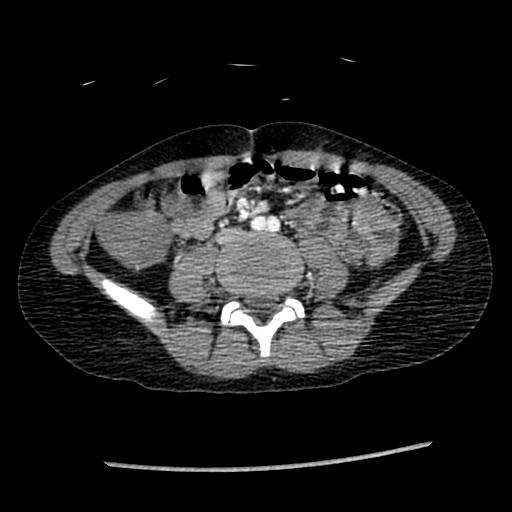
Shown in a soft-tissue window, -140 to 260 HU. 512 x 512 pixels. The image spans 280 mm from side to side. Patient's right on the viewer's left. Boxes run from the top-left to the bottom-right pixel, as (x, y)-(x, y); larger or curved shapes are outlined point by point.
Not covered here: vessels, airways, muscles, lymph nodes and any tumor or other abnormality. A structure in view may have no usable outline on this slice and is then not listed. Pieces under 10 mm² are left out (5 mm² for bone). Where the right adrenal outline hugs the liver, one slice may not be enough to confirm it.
Transverse CT slice, boy aged 10, contrast-enhanced.
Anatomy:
[{"structure": "large intestine", "location": ["outline (143, 191) (151, 194) (157, 212) (163, 217) (172, 233) (173, 241) (162, 261) (141, 269) (129, 269) (104, 252) (95, 236) (94, 225) (98, 219) (111, 211) (131, 210) (136, 196)", "(364, 234)-(399, 267)"]},
{"structure": "small intestine", "location": ["outline (245, 153) (368, 176) (383, 189) (387, 200) (400, 209) (403, 222) (397, 231) (375, 236) (367, 244) (361, 263) (350, 266) (322, 235) (296, 232) (286, 223) (284, 212) (294, 205) (289, 187) (253, 183) (229, 200) (228, 209) (215, 222) (206, 240) (191, 242) (177, 236) (160, 207) (162, 183) (186, 172) (221, 169)"]},
{"structure": "skeleton", "location": ["outline (108, 282) (122, 287) (144, 300) (149, 304) (151, 308) (151, 315) (149, 317) (139, 316) (122, 305) (107, 292) (105, 284)", "outline (289, 298) (294, 299) (301, 304) (304, 315) (301, 317) (297, 315) (294, 319) (283, 322) (275, 330) (270, 340) (269, 354) (267, 356) (261, 355) (259, 341) (245, 326) (242, 324) (232, 324) (229, 320) (226, 324) (222, 322) (221, 315) (223, 308) (228, 303) (234, 301) (239, 305) (236, 308) (244, 314) (250, 316) (257, 326) (266, 326) (273, 317) (286, 306) (285, 302)"]},
{"structure": "outer skin contour", "location": ["outline (287, 121) (315, 124) (370, 144) (444, 180) (468, 201) (489, 244) (492, 283) (481, 317) (458, 344) (428, 361) (363, 375) (331, 387) (254, 394) (192, 393) (149, 389) (86, 373) (61, 357) (33, 330) (19, 304) (18, 269) (30, 231) (56, 201) (122, 160) (179, 132) (214, 124) (251, 127)"]}]